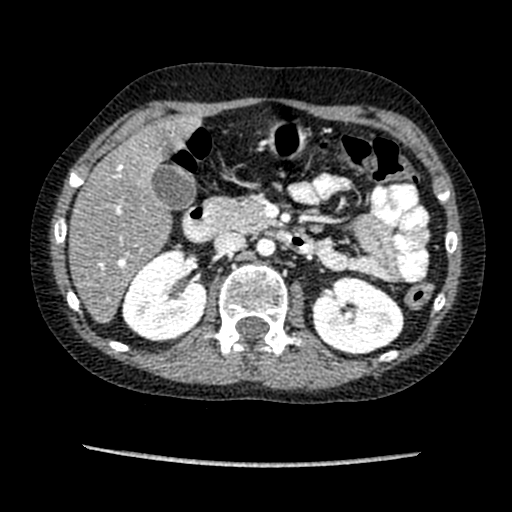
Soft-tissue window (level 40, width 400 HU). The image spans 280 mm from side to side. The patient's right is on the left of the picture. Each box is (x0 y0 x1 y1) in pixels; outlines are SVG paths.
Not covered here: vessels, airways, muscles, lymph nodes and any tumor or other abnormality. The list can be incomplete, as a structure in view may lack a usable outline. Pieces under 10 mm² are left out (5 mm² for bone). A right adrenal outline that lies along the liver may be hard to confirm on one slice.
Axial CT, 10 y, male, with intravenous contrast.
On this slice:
The liver is at outline M173 115H195L201 121L176 151L152 166L147 176L150 193L170 214L167 239L130 277L111 319L99 323L82 302L70 270L68 238L76 199L91 171L109 153L146 125Z. The right kidney is at outline M171 250H179L188 257L180 280L184 284L199 283L205 287L203 312L190 329L176 337L148 339L137 334L126 323L122 312L124 297L135 275L151 260Z. The gallbladder is at (149 164 195 209). Large intestine: outline M202 125L208 126L214 132L215 147L202 172L198 176H195L188 170L174 163L171 158L187 143L198 128Z; outline M346 133L363 137L386 136L393 139L417 171L420 181L416 183L410 179H399L375 183L356 167L347 163L333 149L325 150L320 147L322 140L334 139Z; (404 282 434 309). The duodenum is at (181 204 214 243); (274 230 314 254). The pancreas is at (205 196 275 232). Spinal canal at (237 318 267 339). Stomach: (269 120 304 159). The small intestine is at (286 173 353 205); outline M397 182L415 185L419 201L428 214V260L424 277L414 282L391 283L358 271L335 270L324 265L316 256L315 244L327 236L334 250L348 258L365 254L350 232V224L359 214L371 211L370 198L376 186Z. The left kidney is at outline M343 277L361 279L395 302L401 311L403 324L394 339L366 353H351L330 346L318 335L313 323V305L318 298L330 293L333 283Z. The bones are at (54 220 66 242); (68 292 78 309); (70 173 82 186); (110 342 127 351); outline M249 265L265 266L278 274L282 280L287 293L282 329L286 337L299 338L301 340L299 346L285 345L278 354L263 349L268 345L264 338L269 331V324L257 315H245L234 326L238 334L234 343L243 349L235 350L232 344L227 353L222 351L220 341L216 337L222 326L218 304L220 294L230 277L240 268Z; (380 351 396 361); (434 294 445 309); (446 231 457 252). The skin surface is at outline M194 62L355 68L395 82L424 107L475 190L485 234L483 282L475 317L455 350L430 374L402 391L370 401L310 405L261 400L198 401L148 395L113 385L80 365L55 338L38 307L30 269L32 217L48 172L65 148L125 86L154 70Z.